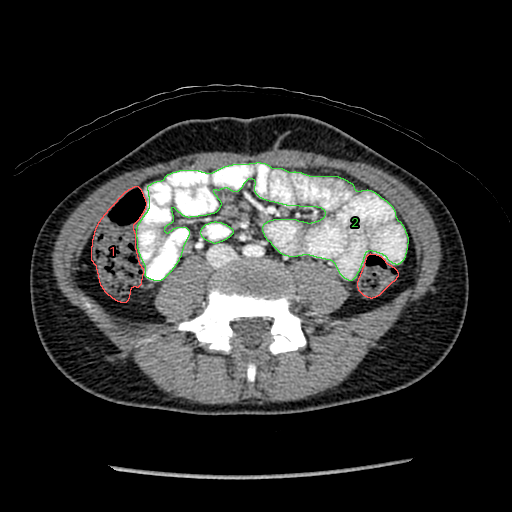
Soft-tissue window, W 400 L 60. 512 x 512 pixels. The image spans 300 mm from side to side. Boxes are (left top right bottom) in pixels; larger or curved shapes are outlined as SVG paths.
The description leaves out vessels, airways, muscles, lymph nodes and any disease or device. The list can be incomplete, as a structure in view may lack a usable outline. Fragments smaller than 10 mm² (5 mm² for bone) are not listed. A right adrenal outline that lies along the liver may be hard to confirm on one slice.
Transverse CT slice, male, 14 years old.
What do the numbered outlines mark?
1: large intestine
2: small intestine
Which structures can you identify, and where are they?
- Large intestine: outline M134 186L141 189L146 201L143 213L133 225L135 248L143 274L141 284L131 288L128 300L120 302L108 295L100 285L96 266L91 260V246L100 219L125 191Z; (357 253 398 298)
- Small intestine: outline M256 162L310 176H338L352 183L357 191L367 189L375 192L393 207L405 229L408 243L404 259L395 264L381 253L369 250L356 276L348 280L329 259L280 253L264 236V223L273 219L310 223L321 219L325 212L316 206L286 205L263 199L255 193V182L249 178L238 191L226 187L214 189L221 202L214 213L187 217L172 207L173 221L164 230L167 233L176 227H186L189 235L179 260L163 279L146 277L137 248L136 228L149 207L147 186L179 170L211 173L232 164Z; (200 221 233 243)
- Bones: outline M212 292L227 296L235 294L256 300L274 301L283 298L287 303L288 311L299 320L305 344L295 350L275 354L270 350V345L274 341L271 333L274 318L267 315L265 317L241 316L232 319L228 324L232 330L228 340L229 349L210 348V344L200 341L193 331L178 328L181 323L191 321L205 311Z; (247 367 255 380)
- Skin surface: outline M281 113L311 116L339 128L417 177L448 209L465 251L468 300L461 330L447 355L424 377L392 393L281 415H195L135 407L102 399L73 383L47 355L38 336L31 307L32 252L38 233L50 213L82 183L172 124L199 118H249Z